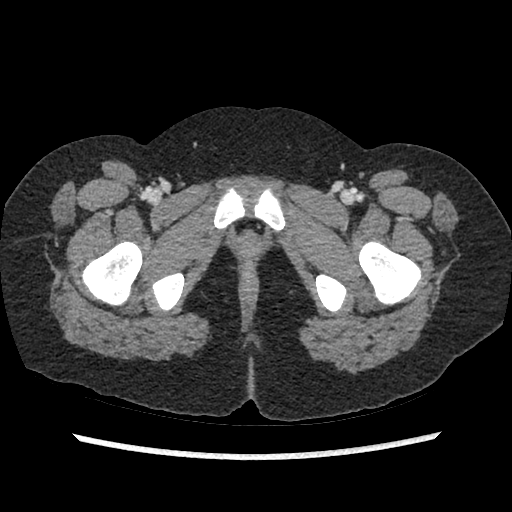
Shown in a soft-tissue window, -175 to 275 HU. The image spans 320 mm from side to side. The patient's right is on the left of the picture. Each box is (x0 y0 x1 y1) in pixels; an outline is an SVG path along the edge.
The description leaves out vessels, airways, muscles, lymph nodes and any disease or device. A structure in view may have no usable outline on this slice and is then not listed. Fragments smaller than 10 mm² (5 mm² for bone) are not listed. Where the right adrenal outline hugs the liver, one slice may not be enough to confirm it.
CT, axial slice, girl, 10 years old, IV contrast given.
Anatomy:
[{"structure": "right proximal femur", "location": ["outline M126 241L132 242L139 247L142 255V265L131 284L126 301L122 305L115 306L103 301L92 293L85 285L82 273L90 262Z"]},
{"structure": "left proximal femur", "location": ["outline M371 241L377 242L392 252L406 257L417 266L421 273L420 279L411 293L395 304L386 305L379 300L370 279L358 261L360 250L367 242Z"]},
{"structure": "other bones", "location": ["(152 273 184 310)", "(213 188 244 228)", "outline M267 189L277 200L284 218L285 224L279 230L273 228L261 218L255 215L254 207L258 202L260 196Z", "(315 274 346 311)"]},
{"structure": "skin surface", "location": ["outline M226 106L298 110L326 122L363 146L413 144L441 152L462 165L480 183L510 225V297L498 326L421 391L374 409L303 421L269 419L251 405H244L220 417L168 413L54 381L31 369L20 353L1 297V214L15 188L40 160L70 142L99 135H121L145 142L189 116Z"]}]